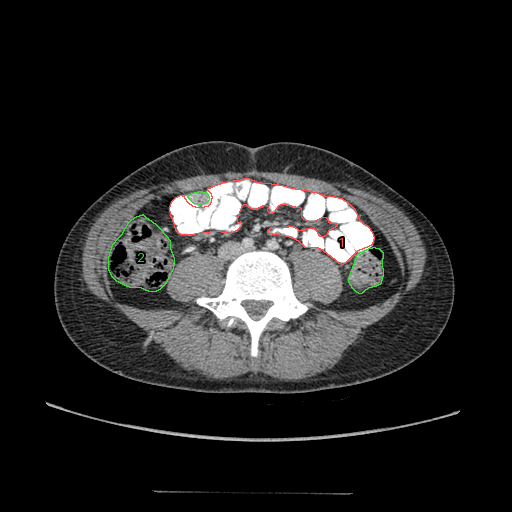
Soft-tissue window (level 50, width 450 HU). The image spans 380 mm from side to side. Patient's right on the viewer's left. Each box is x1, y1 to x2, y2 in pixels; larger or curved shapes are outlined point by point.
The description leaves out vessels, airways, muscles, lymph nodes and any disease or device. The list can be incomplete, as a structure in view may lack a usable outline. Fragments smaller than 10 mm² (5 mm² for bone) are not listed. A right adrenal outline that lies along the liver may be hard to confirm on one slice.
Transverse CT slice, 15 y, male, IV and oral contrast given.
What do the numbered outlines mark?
1: small bowel
2: large bowel
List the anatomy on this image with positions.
The small bowel is at outline [243, 178, 342, 198, 372, 231, 372, 244, 358, 250, 341, 264, 317, 247, 304, 247, 291, 237, 268, 233, 270, 227, 293, 226, 299, 230, 314, 228, 323, 236, 337, 225, 325, 217, 307, 221, 301, 217, 299, 207, 285, 204, 279, 205, 272, 213, 267, 211, 266, 205, 252, 209, 244, 204, 237, 218, 241, 226, 231, 233, 180, 234, 175, 230, 169, 211, 175, 197, 182, 195, 196, 207, 207, 206, 212, 197, 207, 188]; area 43.8 cm². Large bowel: outline [142, 214, 155, 223, 168, 237, 174, 257, 173, 269, 166, 283, 156, 291, 126, 286, 116, 281, 108, 270, 108, 256, 112, 244, 127, 223]; x1=187 y1=191 x2=209 y2=204; x1=348 y1=247 x2=383 y2=293; area 28.9 cm². The bone is at outline [254, 251, 270, 252, 285, 263, 293, 293, 307, 308, 297, 317, 286, 321, 273, 317, 259, 335, 256, 355, 251, 353, 251, 334, 243, 320, 229, 315, 220, 319, 209, 308, 197, 302, 197, 299, 202, 297, 218, 297, 223, 291, 232, 263, 242, 254] with a hole [246, 299, 271, 300, 273, 305, 261, 319, 254, 321, 240, 305, 240, 302]; x1=228 y1=318 x2=233 y2=325. Body surface (skin) at outline [202, 142, 231, 142, 251, 147, 291, 142, 321, 148, 366, 170, 421, 212, 438, 233, 453, 275, 453, 301, 449, 316, 428, 349, 410, 363, 376, 379, 302, 393, 205, 393, 161, 387, 122, 377, 83, 353, 62, 326, 54, 295, 56, 265, 68, 234, 94, 202, 128, 175, 164, 154].